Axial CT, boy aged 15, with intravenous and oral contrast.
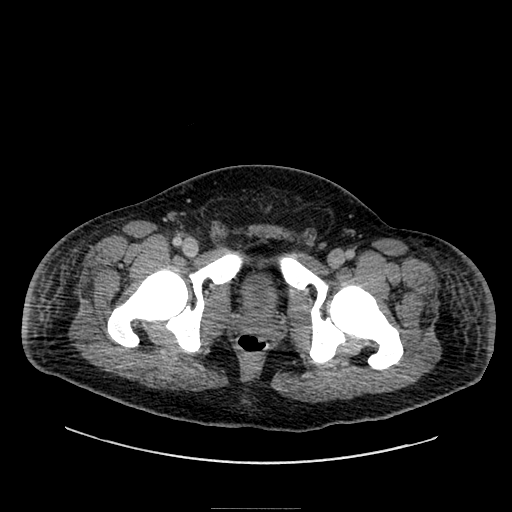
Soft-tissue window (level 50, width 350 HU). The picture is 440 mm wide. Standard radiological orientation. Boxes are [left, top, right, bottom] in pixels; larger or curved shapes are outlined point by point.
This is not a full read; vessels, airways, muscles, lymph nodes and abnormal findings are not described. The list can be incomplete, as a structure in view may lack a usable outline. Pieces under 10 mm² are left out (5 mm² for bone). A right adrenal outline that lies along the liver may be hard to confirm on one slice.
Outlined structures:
[{"structure": "right proximal femur", "location": ["outline 159,271 170,271 183,281 187,292 185,304 178,313 167,319 132,317 129,321 129,328 138,342 131,346 125,346 109,333 108,320 113,311 122,306 150,275"]},
{"structure": "rectum", "location": ["outline 242,333 259,334 263,336 268,342 268,347 259,366 254,372 247,371 242,366 240,361 235,343 235,338"]},
{"structure": "urinary bladder", "location": ["outline 254,274 265,274 269,276 273,282 276,293 276,306 273,313 269,315 249,315 242,308 241,290 243,281 247,277"]},
{"structure": "left proximal femur", "location": ["outline 350,286 357,286 369,293 374,298 381,314 397,331 403,351 395,362 385,368 374,367 368,362 369,358 376,354 380,348 375,340 346,333 332,320 331,302 333,297"]},
{"structure": "other bones", "location": ["outline 227,254 236,255 240,259 239,267 234,276 223,283 214,283 210,277 206,277 202,281 201,294 204,301 204,308 199,326 200,346 196,351 190,352 185,350 180,346 173,332 166,327 166,324 170,318 178,314 185,306 189,306 191,310 196,306 197,298 190,275", "outline 290,257 318,277 327,286 325,298 318,309 320,317 324,321 329,318 344,334 345,340 343,343 340,343 336,347 332,357 324,362 316,362 309,353 312,343 311,310 317,299 318,291 310,282 303,289 298,289 286,281 282,271 281,261 284,258"]},
{"structure": "skin surface", "location": ["outline 243,164 286,166 326,178 346,189 391,226 430,234 464,253 485,279 495,308 495,340 480,377 468,387 386,419 330,425 312,431 271,431 255,427 202,425 148,413 44,373 28,360 21,333 24,300 36,267 54,244 97,216 145,200 199,174"]}]